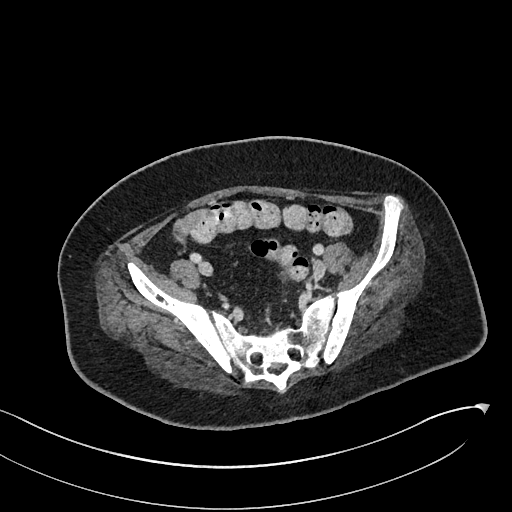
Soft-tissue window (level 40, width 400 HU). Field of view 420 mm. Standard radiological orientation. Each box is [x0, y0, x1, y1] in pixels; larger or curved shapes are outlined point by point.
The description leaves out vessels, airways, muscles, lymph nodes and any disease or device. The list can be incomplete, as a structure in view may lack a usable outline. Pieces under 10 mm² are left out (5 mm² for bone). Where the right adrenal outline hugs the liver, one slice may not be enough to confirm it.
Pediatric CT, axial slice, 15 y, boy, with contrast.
On this slice:
Small bowel at outline 204,207 207,209 205,213 198,216 191,223 188,230 187,239 185,242 181,243 178,241 174,237 171,230 174,221 187,212. Large bowel at outline 258,199 271,201 279,206 306,203 340,206 350,215 353,230 345,236 330,236 323,231 294,231 281,224 266,229 250,226 228,233 219,231 206,243 198,243 192,239 190,228 193,222 204,215 214,203 223,200; outline 259,237 271,238 282,244 294,244 309,263 309,270 307,274 300,281 291,280 286,283 282,282 276,275 276,273 280,270 279,264 276,261 257,257 251,253 249,243 251,240. The bone is at outline 129,263 172,298 203,308 224,349 226,346 213,313 227,319 241,336 267,338 283,330 298,331 305,311 315,301 331,297 333,306 321,347 315,354 316,363 312,367 307,366 309,356 303,355 296,347 289,347 286,350 288,357 300,366 287,377 283,389 263,378 247,381 246,372 231,355 231,371 227,372 178,317 151,302 138,290 129,272 with a hole 254,351 264,355 261,367 249,363 249,355 with a hole 271,361 286,362 288,367 278,376 269,374 266,368; outline 389,196 395,198 400,204 392,254 386,263 372,276 359,295 345,339 337,355 330,363 327,363 324,359 324,351 333,319 338,309 337,295 341,291 355,287 365,277 376,260 382,241 386,197. Body surface (skin): outline 264,136 295,136 343,144 393,160 420,176 449,211 471,264 487,324 481,347 462,361 327,413 229,431 170,425 92,388 78,375 68,355 58,284 60,253 76,221 108,188 147,164 198,146.